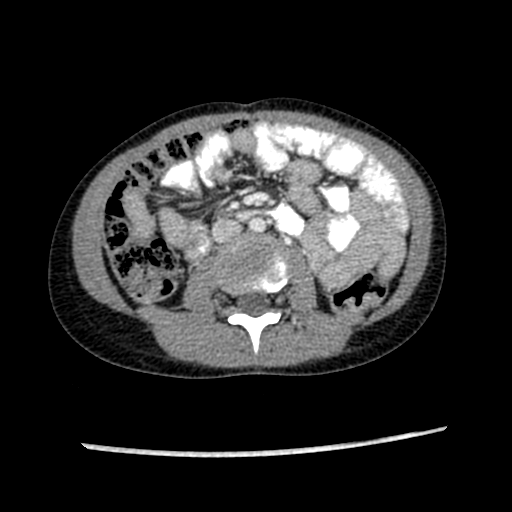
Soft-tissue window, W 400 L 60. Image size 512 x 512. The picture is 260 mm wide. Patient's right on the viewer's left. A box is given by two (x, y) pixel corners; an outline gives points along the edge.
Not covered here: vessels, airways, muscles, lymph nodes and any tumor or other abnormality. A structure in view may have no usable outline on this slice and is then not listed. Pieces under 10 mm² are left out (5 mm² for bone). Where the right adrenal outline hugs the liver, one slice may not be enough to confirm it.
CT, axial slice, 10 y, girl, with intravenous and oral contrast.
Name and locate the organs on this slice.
[{"structure": "large intestine", "location": ["outline (200, 130) (202, 139) (190, 156) (169, 164) (149, 187) (128, 186) (123, 191) (122, 206) (133, 238) (139, 241) (159, 234) (177, 253) (180, 264) (174, 292) (161, 301) (141, 304) (120, 285) (104, 247) (101, 234) (104, 202) (120, 174) (138, 158) (173, 138)", "(222, 119)-(249, 133)", "(328, 270)-(387, 313)"]},
{"structure": "small intestine", "location": ["(124, 188)-(156, 238)", "outline (256, 120) (301, 124) (355, 140) (374, 154) (393, 175) (405, 197) (409, 228) (403, 263) (391, 279) (382, 280) (369, 267) (343, 285) (326, 288) (310, 269) (300, 244) (278, 231) (270, 215) (258, 214) (239, 221) (234, 216) (239, 210) (273, 208) (288, 190) (280, 172) (260, 172) (254, 159) (246, 153) (238, 152) (226, 159) (224, 166) (233, 171) (228, 181) (208, 187) (200, 179) (203, 191) (200, 194) (158, 185) (162, 174) (172, 165) (190, 159) (211, 131) (218, 129) (230, 135) (249, 127)", "outline (162, 206) (172, 208) (183, 218) (188, 220) (199, 220) (205, 224) (211, 235) (213, 246) (202, 259) (188, 261) (184, 256) (184, 252) (180, 248) (169, 244) (165, 240) (158, 218) (158, 210)"]},
{"structure": "bones", "location": ["outline (267, 312) (279, 314) (279, 318) (276, 322) (267, 324) (261, 330) (257, 350) (254, 349) (249, 332) (241, 324) (233, 324) (228, 321) (228, 318) (236, 313) (246, 314) (256, 318)", "(262, 280)-(286, 291)"]},
{"structure": "skin surface", "location": ["outline (274, 97) (309, 100) (359, 118) (395, 139) (429, 174) (443, 207) (446, 253) (441, 289) (424, 323) (400, 346) (373, 361) (319, 375) (242, 375) (206, 379) (167, 377) (114, 365) (80, 346) (59, 322) (48, 290) (48, 259) (54, 229) (79, 181) (114, 147) (168, 114) (208, 102) (249, 102)"]}]